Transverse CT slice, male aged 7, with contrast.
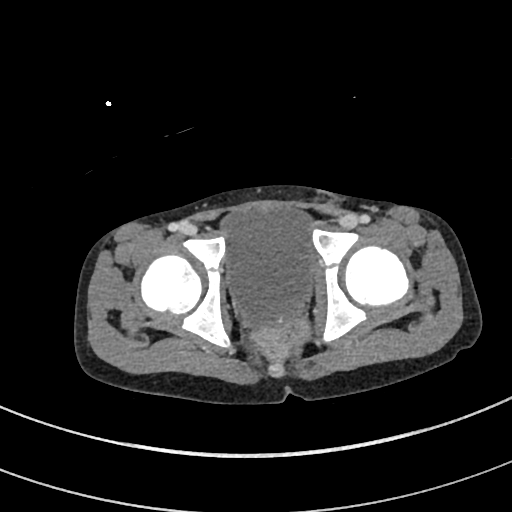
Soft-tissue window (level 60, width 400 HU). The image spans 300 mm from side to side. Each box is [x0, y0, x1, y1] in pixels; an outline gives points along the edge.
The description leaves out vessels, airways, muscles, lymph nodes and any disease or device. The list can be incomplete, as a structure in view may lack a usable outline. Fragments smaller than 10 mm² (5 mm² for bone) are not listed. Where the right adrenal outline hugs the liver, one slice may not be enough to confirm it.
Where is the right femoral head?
Outline 169,255 184,259 195,272 200,282 201,287 197,301 190,309 182,313 174,313 168,309 164,311 154,309 144,301 141,294 141,282 149,266 157,259.
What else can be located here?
- Urinary bladder: outline 266,208 296,208 311,218 313,275 309,299 299,315 257,324 245,319 232,295 222,222 232,212
- Rectum: [249, 318, 309, 363]
- Left femoral head: outline 369,246 390,251 403,266 408,287 406,292 395,301 380,305 362,304 349,293 346,287 346,268 351,256 358,250
- Other bones: outline 219,237 224,239 225,249 216,270 219,273 221,322 229,341 227,346 212,343 182,327 184,319 192,314 203,301 209,287 208,271 204,263 183,244 188,240; [313, 229, 358, 265]; outline 335,266 337,266 338,269 336,276 339,288 352,305 365,313 365,319 339,337 327,341 324,339 327,318 327,288 325,271 327,268
- Outer skin contour: outline 277,184 309,186 414,206 441,218 461,245 479,302 481,329 474,342 447,363 386,387 331,399 288,399 264,405 220,405 145,395 101,383 83,370 74,346 76,292 84,260 104,235 136,218 213,194